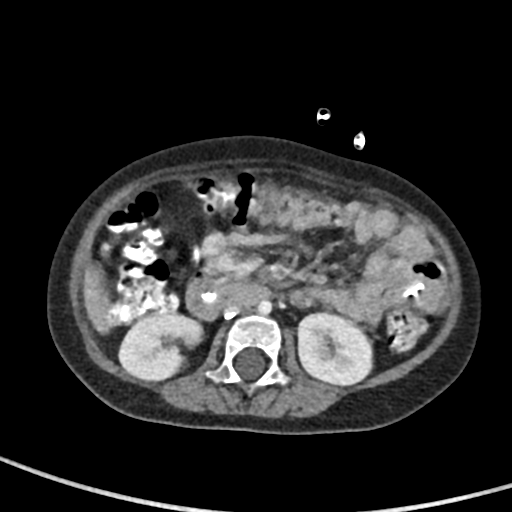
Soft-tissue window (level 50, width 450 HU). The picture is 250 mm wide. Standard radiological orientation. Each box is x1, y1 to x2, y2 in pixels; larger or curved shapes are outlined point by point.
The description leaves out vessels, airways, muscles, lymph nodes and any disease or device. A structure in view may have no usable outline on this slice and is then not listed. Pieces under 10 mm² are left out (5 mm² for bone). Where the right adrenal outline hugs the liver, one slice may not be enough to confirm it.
Axial CT image, 3-year-old male, contrast given.
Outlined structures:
- Liver: x1=83 y1=265 x2=109 y2=332
- Large intestine: outline [144, 190, 154, 190, 169, 215, 185, 272, 180, 308, 177, 313, 144, 317, 131, 326, 111, 327, 97, 255, 108, 239, 105, 223, 109, 215]; outline [230, 172, 248, 172, 261, 180, 330, 196, 344, 204, 344, 208, 353, 214, 354, 222, 338, 229, 297, 232, 253, 223, 238, 225, 216, 212, 206, 215, 203, 212, 205, 202, 188, 187, 188, 179]; x1=386 y1=306 x2=429 y2=355
- Right kidney: outline [174, 314, 196, 320, 204, 332, 202, 340, 191, 350, 181, 337, 175, 339, 179, 352, 187, 357, 185, 368, 167, 378, 153, 381, 139, 379, 129, 374, 119, 360, 119, 348, 126, 334, 145, 318]
- Duodenum: outline [202, 271, 217, 283, 243, 281, 259, 284, 268, 289, 269, 295, 252, 306, 228, 306, 211, 321, 199, 319, 188, 310, 185, 293, 192, 276]
- Small intestine: outline [233, 227, 248, 227, 256, 233, 292, 232, 308, 242, 313, 247, 314, 254, 310, 259, 305, 259, 292, 245, 271, 243, 267, 246, 264, 263, 255, 271, 252, 279, 219, 281, 195, 265, 192, 260, 192, 250, 208, 231, 228, 230]; outline [351, 200, 383, 206, 414, 221, 433, 237, 443, 253, 448, 271, 449, 304, 444, 315, 436, 316, 409, 304, 391, 305, 384, 309, 379, 324, 374, 327, 355, 323, 334, 311, 300, 308, 289, 302, 288, 292, 295, 287, 354, 288, 360, 282, 366, 259, 387, 243, 383, 237, 375, 237, 364, 245, 357, 242, 353, 233, 355, 213, 347, 207]
- Spinal canal: x1=235 y1=348 x2=264 y2=379
- Left kidney: outline [316, 312, 331, 313, 352, 324, 364, 335, 371, 349, 372, 366, 363, 379, 352, 385, 337, 385, 316, 379, 304, 369, 298, 353, 298, 326, 303, 318]
- Skeleton: outline [249, 316, 262, 316, 275, 322, 277, 325, 280, 340, 276, 355, 276, 365, 278, 370, 289, 378, 286, 382, 275, 381, 265, 385, 256, 384, 273, 362, 272, 358, 261, 347, 256, 345, 243, 347, 231, 358, 231, 366, 239, 377, 239, 381, 226, 382, 214, 380, 207, 376, 207, 372, 216, 370, 224, 362, 226, 343, 232, 327, 237, 321]
- Outer skin contour: outline [231, 135, 284, 138, 339, 157, 381, 166, 419, 187, 450, 217, 475, 262, 482, 306, 477, 339, 466, 365, 435, 398, 403, 419, 365, 431, 287, 435, 197, 429, 125, 415, 95, 396, 68, 367, 50, 332, 47, 284, 54, 252, 73, 213, 103, 180, 137, 158, 185, 142]